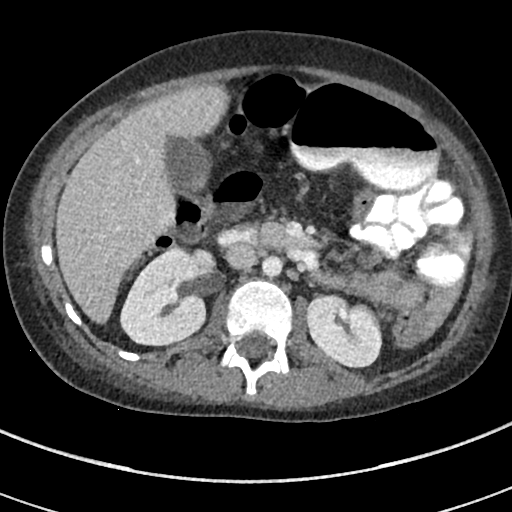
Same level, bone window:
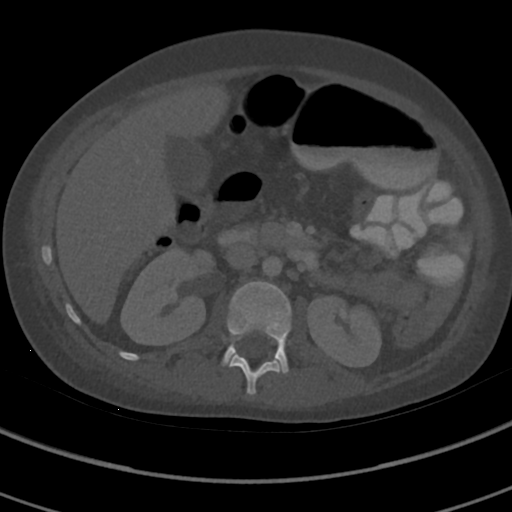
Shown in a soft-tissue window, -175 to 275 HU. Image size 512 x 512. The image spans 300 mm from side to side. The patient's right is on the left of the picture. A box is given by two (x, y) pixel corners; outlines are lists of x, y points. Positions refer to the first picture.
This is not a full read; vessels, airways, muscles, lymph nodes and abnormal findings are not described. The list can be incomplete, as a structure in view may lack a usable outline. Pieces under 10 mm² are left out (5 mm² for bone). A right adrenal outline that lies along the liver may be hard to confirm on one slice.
Transverse CT slice, boy aged 7, with contrast.
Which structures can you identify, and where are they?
Spinal canal: (240, 333)-(270, 359). The liver is at outline (213, 83) (223, 84) (229, 96) (225, 111) (214, 127) (201, 137) (169, 129) (161, 135) (159, 162) (164, 182) (175, 199) (173, 216) (168, 225) (127, 264) (109, 317) (105, 324) (100, 325) (77, 304) (64, 283) (57, 261) (56, 213) (68, 176) (88, 147) (131, 110) (169, 92). Gallbladder at (161, 132)-(212, 192). Stomach: outline (331, 80) (365, 90) (422, 120) (442, 150) (434, 176) (417, 186) (392, 191) (368, 183) (347, 162) (325, 173) (312, 173) (303, 168) (290, 148) (290, 125) (308, 92). The pancreas is at outline (271, 221) (278, 222) (283, 227) (286, 233) (291, 237) (299, 237) (304, 235) (310, 236) (317, 239) (321, 243) (321, 245) (319, 247) (289, 246) (281, 249) (265, 248) (260, 241) (260, 231) (262, 225) (265, 222). Duodenum at (217, 221)-(259, 246); (286, 248)-(320, 271). Small intestine at outline (266, 72) (290, 74) (299, 79) (308, 89) (289, 122) (275, 134) (255, 130) (238, 105) (239, 97) (244, 88) (254, 78); outline (437, 176) (449, 178) (456, 186) (471, 219) (473, 248) (454, 305) (440, 326) (422, 341) (420, 321) (411, 311) (399, 310) (389, 324) (385, 324) (368, 300) (341, 290) (321, 288) (312, 283) (309, 276) (320, 269) (328, 251) (343, 254) (348, 249) (351, 241) (349, 228) (367, 214) (378, 194) (410, 192). Large intestine: outline (238, 167) (252, 168) (265, 178) (265, 187) (256, 203) (240, 218) (219, 227) (197, 243) (175, 243) (154, 253) (126, 281) (124, 274) (129, 264) (172, 223) (177, 209) (176, 195) (203, 192) (223, 174); (225, 110)-(248, 138); (351, 187)-(374, 222); (392, 312)-(419, 349). Right kidney at outline (197, 247) (213, 255) (217, 268) (181, 282) (177, 295) (181, 299) (196, 294) (202, 299) (206, 312) (203, 325) (176, 343) (155, 346) (136, 343) (120, 323) (122, 305) (134, 280) (144, 266) (158, 255) (175, 248) (190, 250). Left kidney: outline (326, 295) (345, 299) (350, 308) (356, 304) (366, 304) (375, 312) (381, 328) (382, 341) (377, 357) (369, 365) (363, 367) (342, 365) (313, 340) (308, 329) (306, 312) (311, 301). Bones: (42, 246)-(51, 264); (66, 303)-(80, 323); (119, 351)-(138, 360); outline (257, 281) (273, 284) (282, 291) (289, 302) (290, 329) (284, 346) (288, 370) (285, 373) (267, 371) (262, 374) (255, 381) (255, 393) (250, 394) (247, 393) (248, 384) (242, 369) (239, 366) (223, 365) (222, 361) (232, 342) (236, 353) (247, 361) (252, 371) (274, 358) (278, 344) (263, 330) (253, 328) (233, 340) (238, 336) (231, 335) (227, 325) (229, 306) (235, 292) (245, 284). The skin surface is at outline (238, 30) (281, 30) (334, 36) (394, 56) (427, 78) (457, 108) (485, 148) (510, 199) (510, 311) (486, 358) (452, 389) (384, 413) (319, 423) (149, 413) (115, 405) (73, 387) (43, 361) (25, 335) (1, 269) (1, 216) (16, 177) (36, 143) (82, 97) (134, 62) (180, 42).